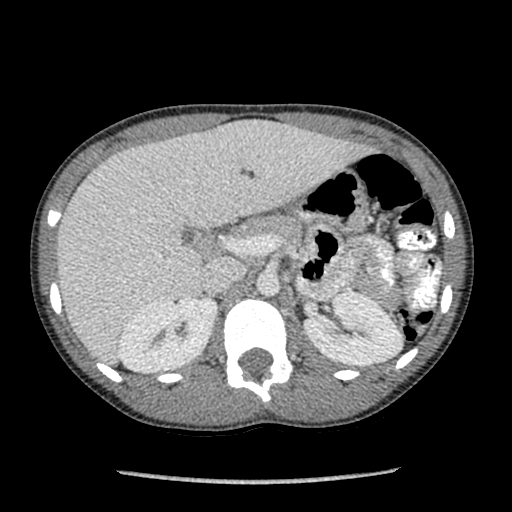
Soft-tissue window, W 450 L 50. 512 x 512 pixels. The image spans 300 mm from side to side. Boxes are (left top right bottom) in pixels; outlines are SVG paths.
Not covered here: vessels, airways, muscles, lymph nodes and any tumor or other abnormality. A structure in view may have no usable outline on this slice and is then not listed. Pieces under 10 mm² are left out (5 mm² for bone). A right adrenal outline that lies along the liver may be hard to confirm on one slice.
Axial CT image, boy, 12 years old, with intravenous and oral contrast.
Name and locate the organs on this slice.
[{"structure": "spinal canal", "location": ["outline M255 348L265 350L271 355L272 358L268 370L263 374L250 373L244 370L240 364L241 356L246 351Z"]},
{"structure": "liver", "location": ["outline M242 119L288 124L376 150L337 169L286 205L222 225L185 227L180 232L181 241L187 246H194L208 261L225 260L232 264L236 270L234 278L203 295L159 298L143 305L127 319L117 335L115 349L119 363L109 365L98 361L72 329L58 273V231L75 191L89 173L123 149Z"]},
{"structure": "gallbladder", "location": ["(181 228 195 243)"]},
{"structure": "stomach", "location": ["outline M344 168H349L354 173L366 196L368 221L363 231L345 233L326 221L301 219L287 210L290 205L323 180Z"]},
{"structure": "pancreas", "location": ["outline M268 215L287 216L297 220L301 225V238L299 244L296 246L289 245L285 243L276 233L271 231H263L244 237L236 233V226L242 222L250 218Z"]},
{"structure": "small intestine", "location": ["outline M314 222L327 224L347 238L373 233L386 240L396 252L417 251L438 256L442 262V273L435 304L415 307L398 303L388 310L366 293L352 288L342 289L323 301L298 293V258L306 229Z"]},
{"structure": "large intestine", "location": ["outline M383 151L393 156L415 176L433 205L437 233L435 245L430 250L410 249L394 243L388 217L370 196L358 175L355 166L358 160Z", "outline M401 306L417 310H427L431 308L435 310L433 319L426 331L416 341L412 343L406 341L403 337L396 321L395 313L397 308Z"]},
{"structure": "right kidney", "location": ["outline M204 297L216 302L217 312L207 344L195 359L182 367L156 373L136 372L123 364L118 355L120 337L139 310L159 301L178 303L185 298Z"]},
{"structure": "left kidney", "location": ["outline M345 290L364 294L384 310L403 340L398 353L376 363L348 365L326 357L312 343L304 330V319L311 313L329 316L333 310L334 297Z"]},
{"structure": "bones", "location": ["(48 210 60 225)", "(50 285 61 312)", "(98 364 120 381)", "(159 374 180 382)", "outline M244 300H260L271 305L279 313L285 329V352L291 370L285 381L273 383L269 387V398L266 401L250 389L233 387L228 382L224 323L230 310Z with a hole M253 347L267 350L274 359L270 367L271 377L260 385L245 380L237 363L238 358Z", "(336 370 357 379)", "(397 350 416 367)", "(441 287 451 311)", "(444 213 453 236)"]},
{"structure": "skin surface", "location": ["outline M276 103L326 104L376 114L411 133L437 157L461 195L471 227L473 279L461 323L444 353L423 377L386 408L360 421L321 428L263 424L230 431L163 429L136 421L102 399L72 372L42 325L30 279V239L42 193L74 149L98 131L134 114L182 104Z"]}]